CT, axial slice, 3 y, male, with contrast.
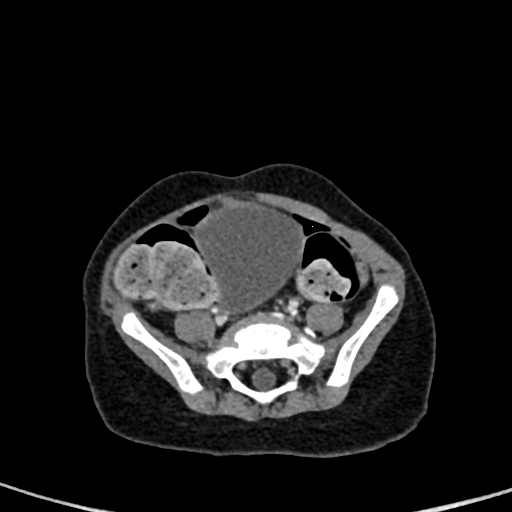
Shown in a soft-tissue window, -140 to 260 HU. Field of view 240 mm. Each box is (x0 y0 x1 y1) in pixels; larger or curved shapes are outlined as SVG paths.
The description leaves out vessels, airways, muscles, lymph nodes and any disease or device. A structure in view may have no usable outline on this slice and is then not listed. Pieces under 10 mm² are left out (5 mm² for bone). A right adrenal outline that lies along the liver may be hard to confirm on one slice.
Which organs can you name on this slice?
Large bowel and bladder.
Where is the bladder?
Outline M236 205L264 208L287 217L301 232V246L294 270L280 287L257 305L231 312L217 301L216 276L196 241L195 230L214 211Z.
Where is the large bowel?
Outline M202 203L210 204L211 210L195 226L192 235L216 283L213 302L203 308H166L149 312L146 305L155 299L124 296L113 281L122 251L145 229Z; outline M291 212L331 226L358 250L367 265L369 277L352 299L342 303H327L304 298L298 293L296 275L305 238L299 225L290 216Z.
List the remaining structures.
- Bone: outline M129 313L134 314L141 325L154 339L176 353L185 361L194 378L201 386V389L193 393L183 390L168 365L151 348L123 330L122 322L124 316Z; outline M259 323L277 324L286 328L290 333L287 340L288 346L298 343L303 337L324 350L313 370L299 375L295 388L284 391L265 402L235 389L227 378L215 375L208 367L207 360L209 355L223 347L236 348L238 346L234 340L236 333Z with a hole M270 357L291 358L299 365V371L293 378L274 390L268 392L250 390L231 372V366L237 361Z; outline M382 286H389L393 289L397 296L396 303L373 327L361 343L351 363L347 381L340 386L329 385L328 381L334 370L340 350L367 319L372 311L378 292Z
- Body surface (skin): outline M271 164H296L325 176L384 225L408 253L427 295L435 327L434 372L428 406L422 419L409 433L389 445L358 455L327 459L277 455L210 457L151 447L121 437L99 415L85 369L82 284L95 247L112 222L139 194L167 176L184 171L238 174Z